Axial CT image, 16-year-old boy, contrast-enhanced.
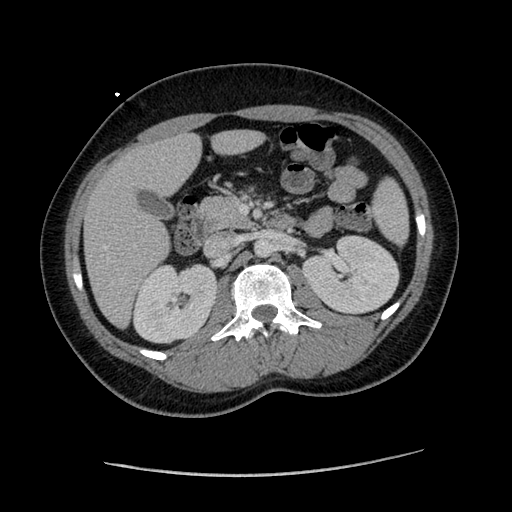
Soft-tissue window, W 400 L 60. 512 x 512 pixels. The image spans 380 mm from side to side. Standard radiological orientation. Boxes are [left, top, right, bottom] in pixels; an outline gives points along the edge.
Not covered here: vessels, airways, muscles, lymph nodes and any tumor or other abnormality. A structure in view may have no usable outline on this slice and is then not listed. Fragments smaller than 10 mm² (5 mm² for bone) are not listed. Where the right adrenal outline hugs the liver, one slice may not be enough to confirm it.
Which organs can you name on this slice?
Spinal canal, liver, gallbladder, spleen, pancreas, duodenum, small intestine, large intestine, right kidney and left kidney.
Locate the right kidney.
Outline 192,264 209,269 216,281 213,302 205,321 189,337 171,343 146,339 134,325 136,299 142,283 162,265 168,265 181,273; 28.3 cm².
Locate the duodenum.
Outline 197,206 199,206 205,214 208,226 207,237 203,242 199,244 195,241 191,229 193,211; outline 274,214 290,215 295,218 295,222 288,229 276,229 268,224 268,220; 4.8 cm².
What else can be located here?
Spinal canal: outline 262,305 271,305 276,308 276,314 269,321 261,321 253,317 252,315 253,309
Liver: outline 186,132 198,135 201,141 199,159 188,177 168,195 144,186 135,191 135,201 140,209 165,227 169,248 137,288 129,323 121,328 105,315 92,290 84,245 86,206 98,181 118,158 140,146; outline 238,129 260,132 265,136 260,143 242,152 220,153 214,149 212,144 213,135 229,130; 72.1 cm²
Gallbladder: outline 140,188 149,190 164,199 172,207 173,213 168,217 159,217 146,211 141,207 137,200 137,192; 3.8 cm²
Spleen: outline 386,177 392,178 399,187 403,194 407,209 408,235 406,241 402,245 398,245 391,241 382,233 373,215 372,199 374,193 381,180; 10.1 cm²
Pancreas: outline 214,196 227,197 232,199 239,210 249,220 250,226 226,227 217,231 213,231 210,227 208,215 201,206 201,203 206,198; 6.5 cm²
Small intestine: outline 306,120 334,123 344,130 344,135 333,143 334,163 338,165 350,156 356,156 357,166 367,174 367,184 355,189 355,197 352,200 331,200 327,193 333,181 321,171 316,173 315,185 308,193 291,193 282,186 282,173 293,163 294,158 292,153 280,144 278,133 287,124 298,124; outline 324,206 328,206 330,209 333,227 328,233 322,237 315,238 308,233 305,223 308,216 313,211; 29.2 cm²
Large intestine: outline 185,194 191,194 197,200 197,202 190,212 188,219 188,230 197,248 189,256 183,256 177,251 173,238 173,229 176,223 177,203 178,200; outline 361,200 365,201 369,205 371,210 371,226 366,231 351,231 338,227 334,219 334,209 340,205 350,204; 11.3 cm²
Left kidney: outline 345,236 356,236 377,244 390,254 397,267 398,279 391,295 383,304 369,311 343,312 329,307 314,292 303,270 304,263 310,258 324,252 334,252 338,240; 29.4 cm²
Bones: [74, 274, 81, 286]; [142, 350, 165, 359]; outline 259,264 273,266 287,277 295,309 309,319 318,322 320,326 301,324 295,333 291,333 273,320 277,314 277,308 270,303 262,303 251,311 252,317 261,324 253,328 247,336 237,339 233,335 227,335 214,340 212,337 235,317 234,283 236,279 245,269; [382, 304, 397, 318]; [416, 216, 425, 233]
Skin surface: outline 250,62 295,66 340,80 386,108 427,145 449,184 457,213 459,247 449,292 435,328 419,354 403,370 367,389 330,397 274,391 238,409 209,417 175,417 145,411 106,388 79,359 58,327 46,298 40,266 44,219 72,163 123,100 173,74 208,66